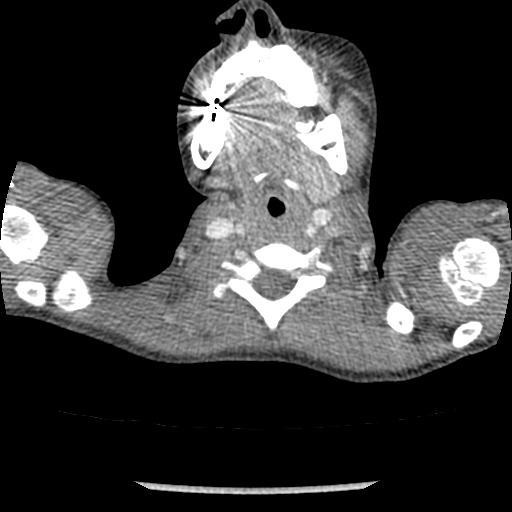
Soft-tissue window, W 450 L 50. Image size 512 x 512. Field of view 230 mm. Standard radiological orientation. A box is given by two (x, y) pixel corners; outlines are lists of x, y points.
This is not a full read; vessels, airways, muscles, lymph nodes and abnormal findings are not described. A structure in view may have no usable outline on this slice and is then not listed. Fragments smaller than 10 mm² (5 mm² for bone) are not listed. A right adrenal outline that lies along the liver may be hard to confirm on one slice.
Axial CT, female aged 6, IV and oral contrast given.
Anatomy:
| Organ or tissue | Where |
|---|---|
| Vertebral canal | (255, 270)-(294, 301) |
| Bone | (1, 205)-(47, 263); (15, 281)-(45, 305); (53, 270)-(89, 311); outline (252, 45) (266, 49) (285, 46) (292, 51) (309, 70) (313, 84) (310, 92) (314, 102) (310, 105) (295, 105) (290, 100) (289, 92) (271, 77) (240, 72) (238, 78) (225, 84) (222, 96) (213, 99) (213, 103) (225, 112) (221, 122) (221, 153) (208, 167) (199, 168) (192, 158) (192, 137) (189, 135) (204, 120) (204, 114) (198, 109) (210, 105) (208, 93) (213, 87) (216, 74) (224, 64); (214, 284)-(224, 297); (222, 258)-(259, 280); outline (297, 275) (322, 275) (325, 278) (325, 282) (319, 288) (306, 291) (304, 295) (281, 316) (276, 326) (273, 328) (266, 323) (264, 318) (252, 304) (231, 288) (229, 283) (231, 278) (244, 281) (250, 284) (252, 289) (261, 297) (270, 301) (275, 301) (287, 295) (293, 289) (298, 281) (298, 278) (296, 277); outline (271, 243) (282, 243) (288, 245) (303, 255) (307, 254) (315, 247) (319, 246) (320, 251) (316, 259) (323, 264) (326, 263) (330, 266) (331, 269) (329, 271) (326, 271) (318, 267) (315, 264) (315, 259) (307, 266) (297, 267) (292, 271) (270, 267) (259, 261) (255, 255) (255, 252); outline (330, 114) (335, 114) (339, 118) (344, 139) (343, 143) (347, 167) (342, 174) (332, 171) (327, 160) (323, 156) (312, 152) (300, 137) (305, 132) (298, 127) (298, 124) (305, 125) (311, 122) (309, 130) (312, 132) (316, 128) (316, 124); (387, 302)-(413, 333); outline (468, 238) (477, 238) (493, 246) (497, 252) (500, 265) (495, 283) (487, 287) (483, 285) (481, 287) (481, 296) (470, 305) (456, 299) (452, 289) (443, 280) (440, 270) (441, 259) (443, 257) (446, 260) (453, 261) (453, 251) (456, 245); (453, 321)-(481, 347) |
| Body surface (skin) | outline (239, 0) (268, 1) (272, 13) (282, 22) (341, 37) (363, 55) (376, 99) (370, 214) (380, 235) (388, 234) (415, 207) (436, 200) (488, 199) (499, 202) (510, 211) (510, 304) (495, 339) (487, 347) (417, 377) (364, 383) (280, 362) (182, 364) (155, 361) (73, 331) (23, 317) (1, 302) (1, 205) (15, 174) (24, 167) (34, 167) (81, 184) (101, 198) (114, 224) (111, 270) (117, 279) (137, 282) (154, 275) (166, 265) (196, 204) (178, 147) (180, 98) (190, 71) (215, 41) (233, 1) |